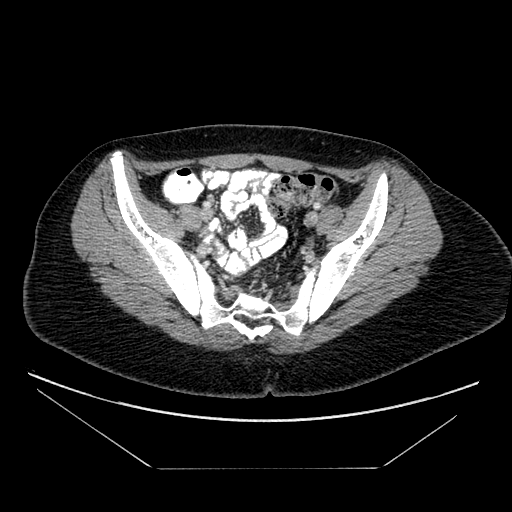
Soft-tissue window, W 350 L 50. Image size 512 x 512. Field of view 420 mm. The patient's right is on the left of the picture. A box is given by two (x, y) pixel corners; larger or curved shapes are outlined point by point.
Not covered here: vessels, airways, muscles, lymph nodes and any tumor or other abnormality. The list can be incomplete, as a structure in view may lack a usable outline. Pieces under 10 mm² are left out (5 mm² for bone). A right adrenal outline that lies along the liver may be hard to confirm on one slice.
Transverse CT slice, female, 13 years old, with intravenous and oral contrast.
Outlined structures:
- Small intestine: outline (205, 167) (221, 170) (266, 169) (279, 174) (269, 189) (265, 205) (276, 222) (287, 229) (286, 240) (274, 252) (239, 276) (233, 275) (215, 259) (212, 244) (202, 240) (200, 231) (216, 217) (221, 224) (216, 236) (229, 250) (228, 236) (237, 226) (244, 228) (248, 242) (259, 236) (265, 227) (254, 204) (229, 221) (220, 208) (220, 197) (225, 188) (222, 185) (210, 188) (203, 183) (201, 173)
- Large intestine: (162, 166)-(202, 204); (267, 172)-(338, 218)
- Skeleton: outline (118, 151) (141, 218) (152, 231) (175, 242) (195, 272) (191, 257) (194, 256) (208, 275) (214, 299) (222, 308) (231, 307) (240, 294) (245, 294) (267, 302) (278, 312) (286, 312) (296, 302) (307, 275) (311, 271) (314, 273) (315, 285) (324, 257) (361, 225) (382, 174) (385, 174) (388, 186) (384, 222) (327, 309) (312, 321) (308, 317) (298, 335) (284, 329) (276, 317) (263, 315) (250, 320) (245, 313) (235, 313) (232, 318) (251, 330) (266, 325) (272, 328) (252, 339) (229, 322) (205, 328) (201, 314) (193, 315) (182, 305) (147, 250) (123, 220) (111, 162)
- Outer skin contour: outline (210, 124) (314, 128) (379, 142) (406, 156) (434, 182) (478, 211) (510, 248) (510, 290) (500, 321) (461, 343) (350, 389) (320, 395) (270, 395) (250, 399) (189, 395) (145, 385) (94, 367) (38, 338) (24, 316) (22, 284) (32, 255) (36, 223) (46, 201) (63, 178) (92, 150) (112, 140)